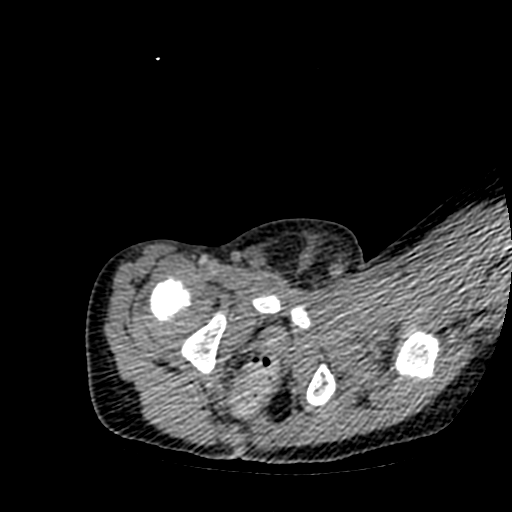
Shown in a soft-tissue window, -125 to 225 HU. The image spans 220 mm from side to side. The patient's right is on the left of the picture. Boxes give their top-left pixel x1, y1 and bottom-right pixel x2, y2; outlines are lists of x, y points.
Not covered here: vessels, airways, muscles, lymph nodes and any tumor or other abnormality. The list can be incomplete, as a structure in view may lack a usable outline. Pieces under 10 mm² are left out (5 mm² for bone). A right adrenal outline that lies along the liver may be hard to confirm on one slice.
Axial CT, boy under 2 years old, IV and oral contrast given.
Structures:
[{"structure": "right femoral head", "location": ["x1=149 y1=279 x2=190 y2=324"]},
{"structure": "rectum", "location": ["outline [257, 353, 270, 353, 280, 360, 282, 368, 280, 383, 254, 420, 240, 422, 229, 413, 226, 407, 225, 389, 236, 367, 247, 357]"]},
{"structure": "prostate", "location": ["x1=253 y1=324 x2=289 y2=359"]},
{"structure": "left proximal femur", "location": ["x1=395 y1=329 x2=441 y2=379"]},
{"structure": "other bones", "location": ["outline [219, 313, 222, 314, 225, 318, 225, 327, 221, 333, 215, 351, 215, 363, 210, 371, 204, 373, 182, 354, 182, 347, 188, 338, 206, 326]", "x1=253 y1=296 x2=279 y2=312", "x1=291 y1=307 x2=309 y2=327", "x1=306 y1=364 x2=335 y2=405"]},
{"structure": "outer skin contour", "location": ["outline [489, 172, 499, 183, 511, 242, 507, 300, 499, 332, 489, 354, 456, 412, 440, 429, 383, 447, 351, 451, 328, 461, 270, 463, 242, 458, 216, 459, 127, 437, 107, 426, 99, 416, 90, 386, 87, 314, 100, 272, 120, 251, 160, 240, 214, 248, 271, 222, 311, 219, 332, 222, 347, 229, 354, 236, 363, 258, 370, 260, 391, 249, 403, 234, 442, 203]"]}]